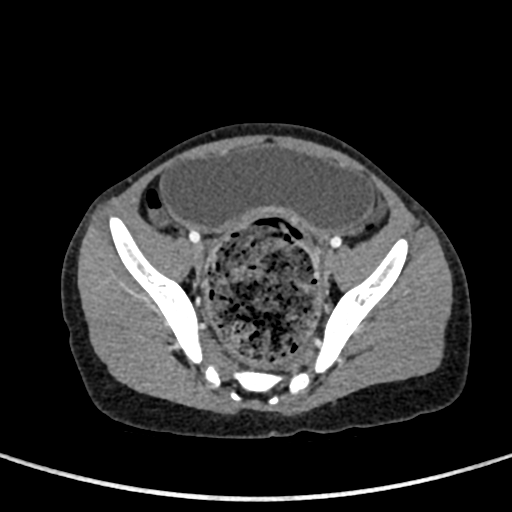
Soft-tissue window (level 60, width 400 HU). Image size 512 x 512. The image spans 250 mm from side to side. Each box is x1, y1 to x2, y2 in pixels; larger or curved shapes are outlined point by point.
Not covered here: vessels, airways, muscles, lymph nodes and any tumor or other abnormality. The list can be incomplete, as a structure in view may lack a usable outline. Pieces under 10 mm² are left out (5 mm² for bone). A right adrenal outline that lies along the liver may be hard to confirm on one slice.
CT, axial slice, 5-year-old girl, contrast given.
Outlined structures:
[{"structure": "large intestine", "location": ["x1=144 y1=186 x2=170 y2=227", "x1=358 y1=220 x2=376 y2=234"]},
{"structure": "urinary bladder", "location": ["outline [262, 143, 292, 146, 361, 173, 373, 187, 369, 213, 345, 229, 319, 231, 285, 211, 265, 209, 219, 231, 206, 232, 183, 225, 169, 212, 160, 193, 160, 181, 172, 162]"]},
{"structure": "rectum", "location": ["outline [264, 214, 285, 218, 304, 233, 315, 256, 321, 287, 319, 315, 311, 336, 296, 354, 273, 366, 250, 365, 225, 349, 210, 321, 203, 285, 206, 260, 219, 239, 241, 222]"]},
{"structure": "bones", "location": ["outline [113, 217, 123, 223, 150, 265, 174, 281, 187, 296, 198, 326, 197, 335, 201, 351, 199, 362, 193, 361, 186, 354, 158, 305, 124, 265, 110, 229, 110, 219]", "x1=206 y1=366 x2=219 y2=385", "x1=235 y1=372 x2=280 y2=391", "x1=290 y1=374 x2=308 y2=392", "outline [400, 239, 405, 240, 407, 251, 395, 281, 361, 320, 333, 362, 323, 371, 316, 371, 315, 365, 324, 340, 326, 324, 334, 308, 348, 291, 371, 275]"]},
{"structure": "skin surface", "location": ["outline [251, 122, 296, 124, 338, 138, 377, 165, 441, 227, 465, 271, 472, 321, 467, 378, 460, 394, 449, 405, 407, 421, 376, 427, 237, 440, 138, 429, 108, 417, 92, 402, 70, 350, 60, 301, 62, 266, 79, 223, 104, 191, 171, 147, 214, 128]"]}]